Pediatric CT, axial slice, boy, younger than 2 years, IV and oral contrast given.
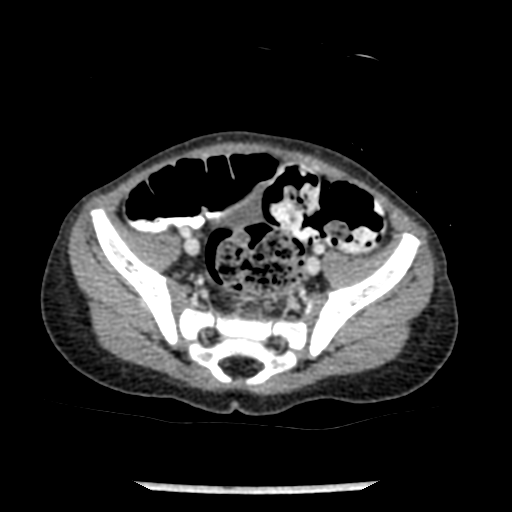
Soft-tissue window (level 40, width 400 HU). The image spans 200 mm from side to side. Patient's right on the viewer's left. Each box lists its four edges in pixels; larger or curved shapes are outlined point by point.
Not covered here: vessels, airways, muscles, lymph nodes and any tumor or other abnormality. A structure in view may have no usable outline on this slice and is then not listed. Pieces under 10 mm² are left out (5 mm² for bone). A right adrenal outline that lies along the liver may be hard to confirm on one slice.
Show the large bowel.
Outline (240, 151) (267, 151) (286, 162) (298, 162) (325, 176) (345, 178) (364, 186) (372, 193) (386, 218) (387, 226) (381, 241) (373, 249) (359, 254) (344, 253) (322, 244) (312, 245) (307, 250) (303, 275) (292, 289) (271, 295) (234, 293) (215, 285) (206, 274) (203, 245) (211, 228) (209, 223) (197, 229) (171, 226) (162, 232) (147, 232) (135, 229) (124, 218) (122, 203) (128, 190) (159, 166) (185, 156); area 36.8 cm².
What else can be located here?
Bladder: outline (260, 185) (264, 187) (261, 190) (258, 199) (258, 208) (260, 215) (259, 219) (245, 221) (240, 225) (229, 223) (215, 223) (216, 218) (233, 211) (243, 204); area 1.2 cm²
Bone: outline (96, 209) (103, 210) (129, 250) (140, 261) (165, 278) (177, 334) (175, 343) (172, 344) (166, 339) (140, 294) (105, 255) (98, 240) (91, 214); outline (187, 308) (196, 312) (206, 314) (209, 313) (214, 319) (212, 325) (206, 325) (201, 327) (197, 331) (194, 339) (187, 339) (183, 336) (180, 330) (180, 316) (183, 311); outline (218, 318) (271, 322) (272, 327) (278, 322) (302, 322) (306, 327) (305, 342) (300, 349) (296, 349) (290, 346) (284, 336) (272, 332) (259, 343) (276, 357) (291, 352) (295, 356) (295, 363) (292, 366) (274, 373) (260, 383) (248, 383) (247, 381) (262, 371) (265, 365) (252, 355) (235, 352) (217, 361) (218, 367) (230, 379) (227, 382) (221, 381) (207, 367) (193, 359) (189, 349) (192, 344) (210, 349) (227, 338) (216, 326); outline (405, 233) (411, 234) (419, 241) (405, 273) (385, 293) (350, 316) (327, 345) (313, 356) (309, 349) (312, 334) (329, 294) (340, 288) (359, 283) (372, 275) (391, 256)
Body surface (skin): outline (224, 132) (288, 137) (330, 148) (362, 167) (430, 225) (447, 264) (456, 303) (457, 331) (447, 359) (422, 386) (383, 402) (317, 401) (267, 416) (224, 415) (175, 401) (110, 389) (82, 374) (59, 352) (44, 324) (41, 287) (50, 251) (68, 213) (96, 188) (191, 140)